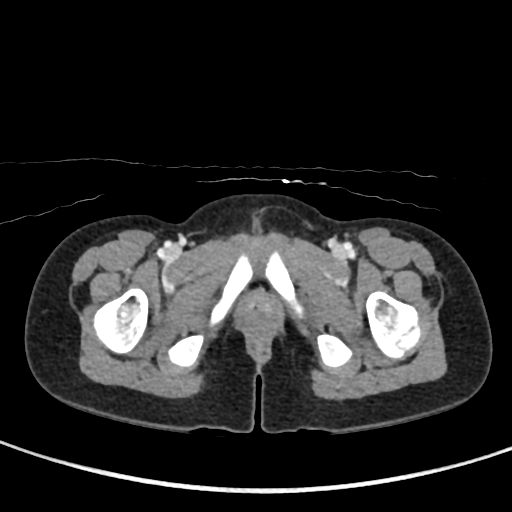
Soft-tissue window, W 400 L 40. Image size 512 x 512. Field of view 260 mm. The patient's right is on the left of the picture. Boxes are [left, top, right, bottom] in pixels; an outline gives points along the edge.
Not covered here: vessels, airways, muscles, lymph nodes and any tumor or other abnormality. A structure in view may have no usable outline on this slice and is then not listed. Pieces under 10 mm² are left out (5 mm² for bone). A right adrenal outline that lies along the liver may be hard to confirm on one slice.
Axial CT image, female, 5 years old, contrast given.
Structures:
Right proximal femur: [95, 289, 147, 351]. Rectum at [250, 320, 267, 345]. The left proximal femur is at outline 375,292 381,292 403,304 411,306 416,312 419,328 418,339 400,356 395,357 385,353 375,340 370,329 366,301. Other bones: [168, 335, 202, 366]; outline 242,256 244,256 247,259 252,272 251,276 232,301 222,318 213,323 211,320 212,312 221,300 224,288 229,277 238,260; outline 274,253 276,253 279,256 288,273 293,286 295,303 286,299 273,286 266,275 267,265 271,256; [317, 334, 351, 366]. Skin surface at outline 250,192 293,196 340,219 391,217 407,220 428,228 447,241 470,269 489,321 491,362 476,393 447,411 377,429 350,433 273,433 260,430 233,433 166,431 115,421 66,405 44,390 28,364 25,321 36,278 62,240 97,220 123,215 178,220 217,198.